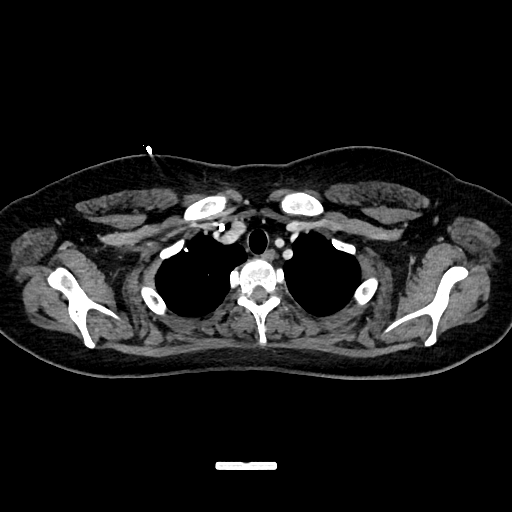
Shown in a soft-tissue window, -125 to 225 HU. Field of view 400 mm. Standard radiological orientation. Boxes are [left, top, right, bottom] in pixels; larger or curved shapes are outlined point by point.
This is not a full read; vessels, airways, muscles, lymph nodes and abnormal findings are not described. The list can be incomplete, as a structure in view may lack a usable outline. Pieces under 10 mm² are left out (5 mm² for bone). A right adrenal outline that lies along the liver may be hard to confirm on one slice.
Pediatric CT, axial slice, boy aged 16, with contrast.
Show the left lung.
Outline 310,233 322,236 336,250 352,256 359,267 359,282 347,302 337,310 324,315 317,315 305,309 290,292 284,276 284,264 294,255 292,247 296,239 302,234.
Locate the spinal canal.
Outline 257,286 263,288 266,292 265,299 259,302 255,301 251,297 252,290.
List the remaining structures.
Right lung: outline 197,236 208,236 223,246 238,244 245,253 245,260 230,271 229,288 215,308 200,315 182,315 166,304 156,286 156,276 165,260 180,251 188,252 189,242
Esophagus: [262, 250, 274, 260]
Bones: outline 58,268 63,268 69,272 89,299 111,311 116,316 114,317 91,307 86,311 85,325 87,332 94,344 93,347 89,347 85,344 84,337 80,329 70,317 68,311 69,301 65,294 62,291 52,287 48,282 48,277 50,274; outline 145,287 151,288 163,301 165,307 162,313 156,313 145,302 142,296 142,289; outline 181,240 183,241 183,245 181,248 175,250 171,255 167,257 162,258 160,256 160,253 163,250; outline 211,196 221,196 224,198 225,201 223,208 220,211 204,218 194,220 187,220 184,217 186,210 192,204 201,199; outline 256,260 263,260 268,263 275,273 276,271 281,270 283,276 282,279 275,283 275,287 272,290 269,291 258,283 251,289 251,292 249,294 247,292 243,293 241,290 241,286 238,283 232,286 230,275 233,271 235,271 237,272 237,276 239,277 243,267 246,264; outline 241,296 244,296 248,300 251,300 256,305 259,306 264,304 271,297 276,297 279,299 279,303 273,307 265,316 263,323 265,335 264,342 260,341 258,325 253,313 245,306 240,305 238,303 238,299; outline 296,193 305,193 315,198 322,207 321,212 315,215 306,215 302,213 289,213 285,211 282,207 282,202 287,196; outline 333,239 344,244 352,245 355,251 351,253 343,249 338,249 333,245; outline 369,279 374,279 377,285 371,297 365,303 362,304 358,301 355,294 360,285; outline 455,266 464,268 468,273 464,278 456,281 450,288 448,294 448,302 437,322 437,326 435,329 435,341 432,344 425,344 433,329 432,317 427,313 407,319 391,329 387,331 386,330 394,322 404,316 416,312 430,304 435,297 443,275 450,268
Skin surface: outline 346,146 376,146 404,152 510,200 511,329 494,345 450,369 401,379 335,379 272,370 94,377 47,363 0,334 0,210 11,202 79,170 143,152 217,165 280,165